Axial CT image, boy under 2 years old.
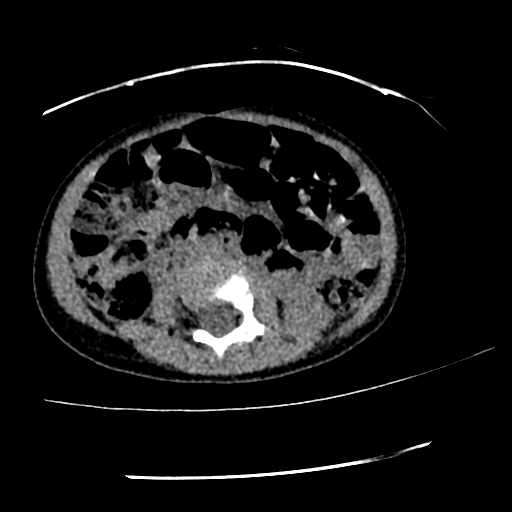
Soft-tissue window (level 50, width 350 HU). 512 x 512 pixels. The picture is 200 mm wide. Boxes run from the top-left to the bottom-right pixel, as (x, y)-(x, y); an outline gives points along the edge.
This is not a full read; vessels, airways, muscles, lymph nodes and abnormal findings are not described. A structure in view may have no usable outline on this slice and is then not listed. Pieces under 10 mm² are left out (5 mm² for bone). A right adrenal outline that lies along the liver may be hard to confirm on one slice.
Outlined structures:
[{"structure": "small bowel", "location": ["outline (208, 116) (236, 117) (294, 128) (321, 139) (338, 151) (357, 174) (381, 219) (382, 241) (377, 264) (320, 274) (315, 280) (310, 301) (286, 301) (276, 296) (256, 263) (237, 258) (225, 244) (213, 238) (200, 239) (168, 253) (153, 255) (147, 239) (134, 235) (107, 251) (70, 257) (65, 246) (67, 219) (102, 161) (129, 142)"]},
{"structure": "large bowel", "location": ["outline (132, 238) (140, 238) (149, 246) (151, 272) (157, 292) (153, 306) (144, 319) (116, 322) (101, 314) (82, 295) (72, 277) (72, 263) (109, 253)", "(314, 268)-(375, 319)"]},
{"structure": "left kidney", "location": ["(282, 302)-(330, 331)"]},
{"structure": "bone", "location": ["outline (238, 273) (241, 273) (247, 280) (247, 292) (252, 296) (252, 315) (258, 323) (263, 325) (264, 329) (263, 333) (257, 334) (250, 341) (231, 343) (222, 354) (219, 355) (209, 344) (196, 341) (193, 338) (193, 333) (197, 330) (204, 330) (215, 338) (221, 338) (242, 324) (244, 314) (234, 305) (231, 298) (212, 296) (220, 283) (223, 283) (232, 274)"]},
{"structure": "body surface (skin)", "location": ["outline (235, 108) (275, 108) (298, 114) (342, 136) (377, 167) (395, 197) (405, 232) (405, 271) (391, 311) (369, 337) (346, 353) (303, 371) (253, 383) (214, 385) (162, 381) (110, 369) (80, 355) (48, 326) (34, 293) (34, 252) (42, 220) (54, 193) (83, 158) (137, 122) (166, 114) (218, 114)"]}]